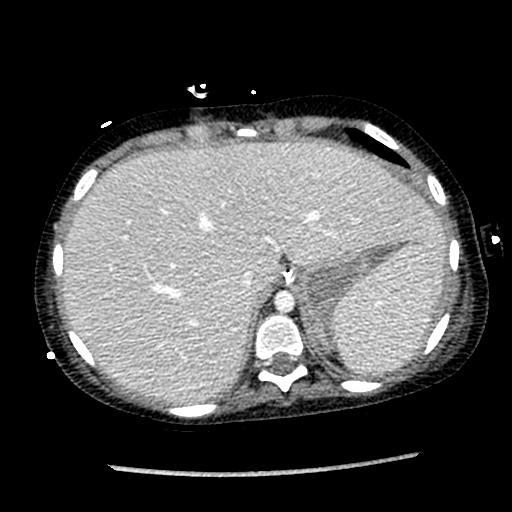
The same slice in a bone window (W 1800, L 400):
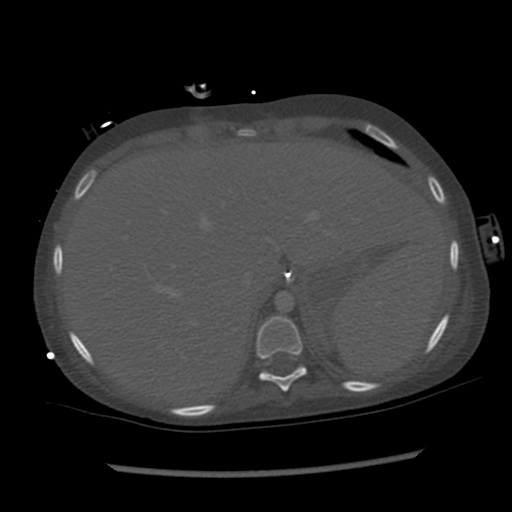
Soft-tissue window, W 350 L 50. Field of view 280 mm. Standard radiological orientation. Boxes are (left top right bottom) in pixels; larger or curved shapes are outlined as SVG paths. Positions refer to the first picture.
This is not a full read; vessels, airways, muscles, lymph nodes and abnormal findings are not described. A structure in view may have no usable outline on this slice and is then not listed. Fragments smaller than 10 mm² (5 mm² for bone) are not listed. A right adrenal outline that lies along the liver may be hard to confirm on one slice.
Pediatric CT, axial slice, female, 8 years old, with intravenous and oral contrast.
Anatomy:
- Liver: outline M288 141L315 142L365 156L431 206L445 236L444 275L439 301L435 300L428 248L418 239L394 242L312 265H298L283 253L277 261L276 274L254 301L237 377L222 395L201 403L169 405L141 397L117 383L98 365L64 307L65 246L86 196L114 168L146 154L248 142Z
- Spinal canal: (268 351 294 374)
- Esophagus: (279 265 301 284)
- Stomach: outline M359 255H368L371 259V264L365 273L341 294L323 314L319 316L310 314L306 307L302 287V279L306 270Z
- Spleen: outline M411 242L425 246L431 271L433 307L425 338L414 355L397 369L378 376L358 373L342 362L336 350L331 332L334 310L352 287Z
- Left lung: outline M351 130H357L382 144L395 153L401 159V162L399 163L392 161L375 153L373 150L352 137L350 134Z
- Bones: (53 245 63 274); (70 332 93 363); outline M91 170H94L96 172L94 181L79 199H75L74 193L76 186L82 177Z; (171 404 214 416); (238 129 255 136); (256 315 302 358); outline M299 366H303L306 369V373L293 380L287 390L285 391L282 390L273 381L262 380L259 377L260 373L263 371L274 375L285 376L290 374Z; (343 380 378 392); outline M367 124L376 127L389 136L394 141L397 147H390L366 132L365 127Z; outline M445 315L448 316V322L442 335L433 348L426 352L428 343L427 341L429 337L438 322Z; (428 176 445 203); (449 241 459 269)
- Skin surface: outline M318 94L372 102L408 123L444 161L476 217L493 231L496 243L487 265V318L481 338L467 361L442 382L384 403L306 417L222 425H174L153 421L108 407L78 388L48 352L36 313L34 272L46 218L79 156L109 129L149 112L199 105L270 102Z